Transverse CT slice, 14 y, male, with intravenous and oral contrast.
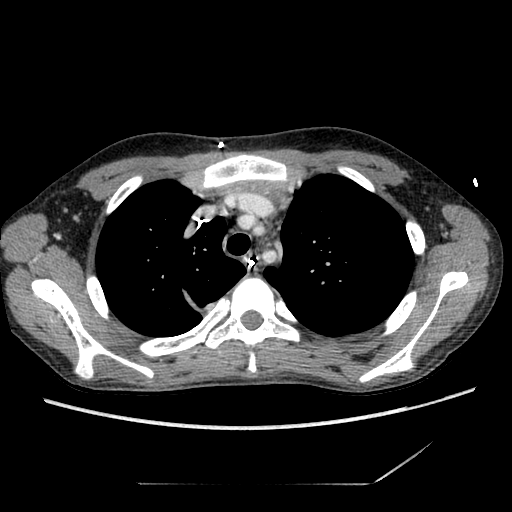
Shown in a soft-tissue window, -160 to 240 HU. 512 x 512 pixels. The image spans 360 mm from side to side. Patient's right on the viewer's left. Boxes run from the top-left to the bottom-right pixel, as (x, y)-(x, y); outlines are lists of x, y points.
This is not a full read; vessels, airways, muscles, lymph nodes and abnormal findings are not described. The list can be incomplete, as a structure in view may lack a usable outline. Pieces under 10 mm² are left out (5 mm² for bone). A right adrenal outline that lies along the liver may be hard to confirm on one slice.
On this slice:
- Right lung: outline (160, 180) (176, 182) (200, 200) (189, 216) (181, 238) (189, 240) (203, 224) (221, 217) (225, 231) (219, 240) (219, 249) (226, 258) (237, 261) (245, 269) (221, 296) (204, 305) (198, 304) (182, 287) (183, 299) (200, 319) (196, 325) (176, 335) (147, 335) (129, 327) (110, 308) (96, 270) (96, 250) (106, 221) (131, 194)
- Spinal canal: outline (249, 310) (258, 312) (261, 317) (260, 323) (253, 328) (247, 327) (243, 323) (242, 319) (244, 313)
- Esophagus: outline (252, 250) (257, 252) (262, 259) (263, 265) (258, 271) (249, 270) (242, 262) (243, 257)
- Left lung: outline (327, 174) (346, 178) (388, 204) (401, 219) (413, 253) (411, 276) (393, 310) (362, 331) (340, 335) (327, 335) (307, 327) (288, 308) (281, 293) (265, 275) (268, 268) (282, 268) (284, 247) (280, 233) (295, 192) (305, 182)
- Skeleton: outline (42, 279) (51, 280) (65, 293) (76, 309) (83, 328) (103, 348) (115, 356) (150, 369) (153, 373) (152, 376) (150, 377) (104, 353) (96, 353) (92, 357) (92, 373) (89, 377) (85, 377) (77, 372) (76, 367) (79, 360) (79, 349) (75, 336) (58, 309) (38, 297) (32, 289) (32, 282); outline (91, 277) (94, 277) (98, 281) (102, 290) (107, 307) (107, 317) (103, 317) (97, 311) (87, 292) (86, 283) (88, 279); outline (137, 176) (141, 179) (140, 183) (115, 208) (108, 212) (108, 204) (117, 190) (125, 182); outline (246, 277) (261, 280) (269, 288) (273, 302) (283, 303) (295, 320) (289, 320) (275, 310) (274, 315) (297, 332) (298, 340) (271, 336) (247, 344) (241, 339) (230, 338) (214, 348) (207, 346) (204, 340) (184, 350) (158, 356) (148, 355) (141, 350) (140, 347) (150, 340) (170, 338) (188, 332) (197, 326) (221, 299) (231, 303) (234, 291) with a hole (228, 309) (231, 312) (230, 316) (211, 332) (206, 340) (208, 331) with a hole (249, 309) (258, 311) (264, 319) (255, 330) (246, 329) (240, 321) (240, 316); outline (240, 155) (258, 156) (275, 160) (285, 166) (285, 179) (242, 179) (218, 186) (204, 187) (204, 172) (208, 167); (249, 353)-(255, 371); outline (340, 168) (350, 168) (359, 173) (370, 182) (373, 187) (373, 190) (364, 187) (352, 178) (342, 173) (339, 169); outline (452, 271) (465, 272) (468, 280) (463, 286) (446, 292) (440, 300) (434, 316) (411, 349) (410, 360) (412, 366) (404, 370) (385, 372) (368, 380) (361, 381) (360, 378) (364, 374) (387, 361) (403, 349) (413, 339) (429, 317) (436, 304) (440, 292) (441, 279) (445, 274); outline (412, 292) (415, 292) (416, 300) (409, 315) (403, 323) (395, 330) (386, 333) (386, 323) (388, 319) (401, 301); outline (408, 222) (416, 224) (422, 231) (424, 237) (424, 248) (420, 253) (416, 253) (414, 251) (410, 242) (406, 230) (406, 225)
- Outer skin contour: outline (318, 126) (363, 132) (407, 154) (463, 196) (485, 216) (499, 236) (503, 271) (491, 309) (470, 338) (427, 377) (390, 391) (365, 394) (343, 393) (309, 385) (224, 385) (176, 391) (105, 393) (66, 383) (16, 336) (1, 294) (1, 226) (58, 178) (111, 144) (141, 134) (173, 132) (198, 136) (248, 136)